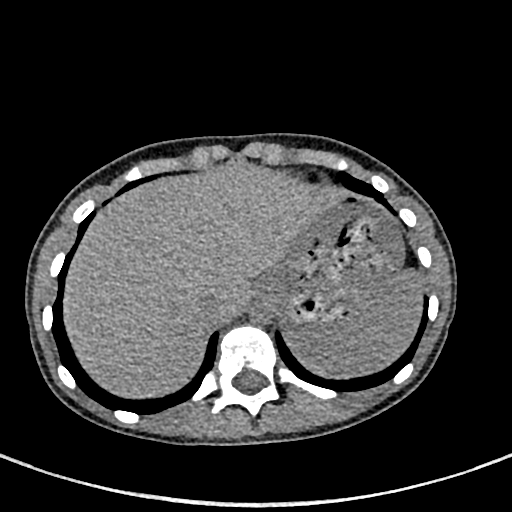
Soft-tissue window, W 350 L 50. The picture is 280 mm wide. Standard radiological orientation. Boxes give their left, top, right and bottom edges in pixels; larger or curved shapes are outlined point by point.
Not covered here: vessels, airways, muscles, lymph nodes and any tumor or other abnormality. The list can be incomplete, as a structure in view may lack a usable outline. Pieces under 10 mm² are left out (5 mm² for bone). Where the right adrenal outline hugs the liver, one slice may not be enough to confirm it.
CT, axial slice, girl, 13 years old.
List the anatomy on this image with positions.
| Organ or tissue | Where |
|---|---|
| Right lung | outline (66, 261) (68, 262) (60, 293) (61, 323) (69, 347) (79, 367) (87, 377) (98, 388) (122, 400) (161, 400) (179, 392) (196, 377) (204, 363) (208, 343) (214, 334) (216, 341) (213, 364) (203, 374) (199, 386) (192, 395) (152, 413) (137, 413) (127, 409) (111, 409) (103, 405) (91, 397) (76, 382) (74, 376) (60, 358) (58, 344) (52, 331) (53, 308) (59, 296) (59, 274); left=79, top=220, right=88, bottom=236 |
| Liver | outline (230, 158) (251, 160) (291, 176) (337, 186) (344, 192) (315, 213) (264, 265) (255, 278) (244, 311) (214, 328) (207, 336) (197, 372) (188, 383) (154, 398) (129, 398) (106, 390) (80, 363) (63, 318) (66, 280) (87, 228) (109, 201) (131, 188) (194, 172) |
| Vertebral canal | outline (245, 369) (260, 372) (268, 380) (267, 384) (255, 394) (249, 395) (242, 393) (234, 386) (235, 377) |
| Stomach | outline (349, 193) (372, 199) (394, 217) (403, 238) (403, 262) (349, 320) (319, 328) (288, 327) (268, 303) (256, 296) (256, 284) (270, 262) (315, 216) |
| Left lung | outline (422, 324) (423, 326) (411, 358) (392, 377) (371, 387) (353, 389) (350, 391) (331, 389) (329, 387) (323, 387) (301, 379) (285, 363) (280, 354) (277, 343) (277, 337) (279, 336) (297, 363) (310, 374) (318, 378) (336, 381) (353, 380) (382, 372) (397, 362) (416, 339); outline (343, 172) (356, 180) (360, 180) (373, 187) (380, 193) (384, 203) (371, 195) (360, 193) (347, 187) (340, 180) (339, 177) (339, 175) |
| Spleen | outline (412, 268) (418, 271) (422, 283) (421, 316) (409, 345) (393, 363) (355, 377) (332, 379) (313, 373) (294, 356) (283, 336) (285, 331) (311, 332) (346, 324) (363, 312) (388, 281) |
| Bone | left=42, top=306, right=52, bottom=329; left=50, top=253, right=64, bottom=276; left=58, top=366, right=75, bottom=388; left=73, top=200, right=93, bottom=222; left=115, top=410, right=138, bottom=423; left=126, top=168, right=140, bottom=179; left=193, top=373, right=216, bottom=400; outline (247, 326) (262, 331) (271, 342) (275, 354) (272, 381) (278, 396) (276, 399) (269, 399) (262, 403) (255, 414) (239, 403) (226, 404) (214, 413) (212, 409) (215, 401) (223, 395) (220, 384) (222, 373) (218, 367) (222, 355) (222, 340) (232, 330) with a hole (243, 367) (259, 370) (269, 378) (272, 384) (252, 396) (240, 393) (231, 385) (231, 379); outline (280, 369) (290, 371) (298, 379) (304, 382) (320, 388) (331, 390) (335, 393) (335, 395) (330, 398) (321, 398) (290, 381) (282, 381); left=372, top=176, right=388, bottom=192; left=394, top=364, right=412, bottom=383; left=400, top=209, right=416, bottom=226; left=418, top=247, right=430, bottom=266; left=428, top=295, right=438, bottom=320 |
| Body surface (skin) | outline (276, 132) (324, 136) (363, 150) (401, 176) (437, 216) (453, 253) (457, 295) (445, 342) (428, 374) (402, 400) (365, 421) (326, 435) (275, 443) (234, 447) (173, 445) (117, 433) (73, 411) (46, 383) (33, 352) (25, 315) (28, 261) (52, 212) (86, 176) (136, 148) (178, 138) |